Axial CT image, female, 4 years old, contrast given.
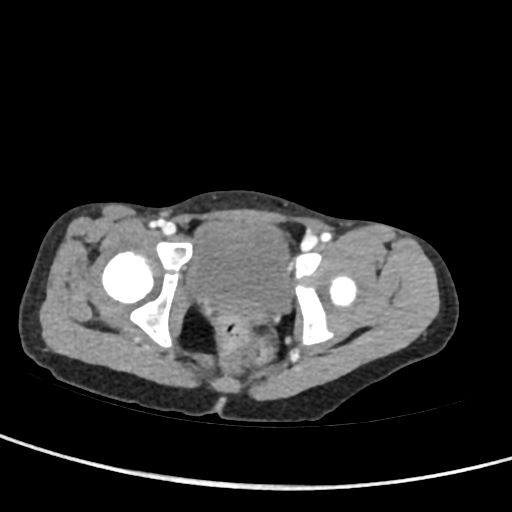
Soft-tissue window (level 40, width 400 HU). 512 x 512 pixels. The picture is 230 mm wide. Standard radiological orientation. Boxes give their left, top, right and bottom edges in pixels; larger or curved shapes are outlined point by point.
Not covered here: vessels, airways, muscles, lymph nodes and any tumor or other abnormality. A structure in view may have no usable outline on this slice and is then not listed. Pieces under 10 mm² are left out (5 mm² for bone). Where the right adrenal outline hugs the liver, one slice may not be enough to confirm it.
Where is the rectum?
Outline (227, 314) (245, 319) (253, 331) (270, 340) (275, 348) (274, 358) (243, 373) (233, 375) (224, 373) (220, 368) (218, 360) (215, 325) (219, 316).
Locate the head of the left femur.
At left=329, top=275, right=356, bottom=306.
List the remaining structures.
- Bladder: outline (232, 219) (263, 221) (282, 233) (292, 283) (292, 298) (285, 309) (268, 307) (236, 294) (198, 298) (190, 290) (187, 280) (197, 228) (208, 221)
- Head of the right femur: left=101, top=250, right=154, bottom=303
- Remaining bones: outline (176, 273) (178, 277) (169, 307) (167, 321) (167, 330) (171, 344) (165, 347) (156, 342) (135, 323) (130, 318) (130, 315) (134, 310) (154, 301) (159, 296) (162, 290) (164, 276) (166, 274) (173, 275); left=156, top=242, right=192, bottom=271; left=296, top=253, right=321, bottom=277; outline (298, 286) (312, 288) (315, 292) (324, 311) (325, 326) (326, 329) (332, 334) (331, 337) (323, 341) (311, 344) (305, 344) (303, 342) (304, 317) (296, 293) (296, 288)
- Body surface (skin): outline (222, 190) (262, 192) (325, 214) (393, 226) (421, 238) (440, 256) (455, 287) (457, 320) (451, 336) (434, 354) (370, 385) (327, 415) (295, 423) (231, 421) (115, 401) (60, 381) (29, 357) (19, 333) (20, 301) (39, 247) (48, 230) (62, 215) (91, 203) (161, 206)